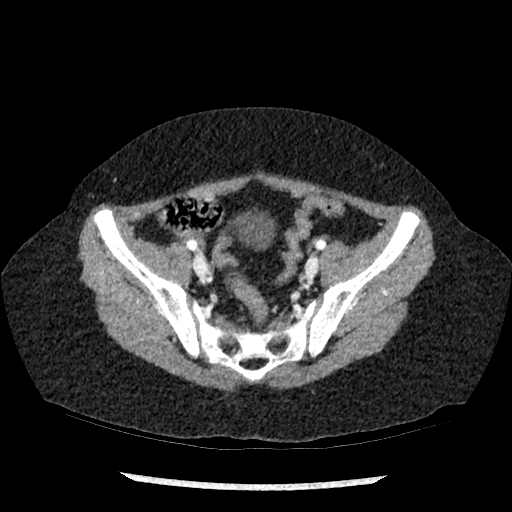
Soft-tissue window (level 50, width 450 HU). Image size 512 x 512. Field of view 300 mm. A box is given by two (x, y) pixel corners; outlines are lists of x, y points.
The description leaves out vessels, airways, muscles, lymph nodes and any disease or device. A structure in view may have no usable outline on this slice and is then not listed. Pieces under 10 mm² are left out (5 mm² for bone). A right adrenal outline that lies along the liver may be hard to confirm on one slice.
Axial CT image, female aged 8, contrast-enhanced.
Outlined structures:
| Label | Position |
|---|---|
| Large bowel | outline (181, 195) (217, 198) (225, 209) (226, 219) (234, 211) (241, 209) (229, 228) (229, 235) (235, 242) (230, 249) (241, 263) (237, 267) (254, 279) (267, 306) (268, 319) (261, 327) (254, 325) (247, 308) (224, 288) (223, 270) (217, 270) (212, 261) (212, 249) (224, 224) (213, 231) (178, 234) (158, 222) (158, 210); outline (310, 193) (323, 194) (339, 200) (347, 206) (348, 211) (340, 217) (317, 218) (313, 222) (311, 235) (300, 247) (304, 256) (297, 274) (286, 284) (273, 288) (270, 284) (272, 277) (283, 264) (279, 251) (286, 245) (284, 228) (294, 218) (294, 207) (298, 206) (305, 196) |
| Bladder | (230, 208)-(278, 249) |
| Gonads | (193, 232)-(206, 251); (305, 234)-(330, 254) |
| Bone | outline (104, 209) (111, 212) (120, 237) (137, 260) (159, 277) (178, 284) (185, 292) (186, 303) (195, 323) (199, 348) (197, 355) (191, 354) (184, 347) (150, 290) (106, 245) (94, 221) (94, 216); outline (313, 301) (316, 304) (312, 315) (306, 322) (306, 343) (301, 357) (282, 362) (268, 370) (260, 378) (253, 380) (229, 366) (218, 361) (213, 363) (209, 360) (201, 345) (199, 322) (193, 311) (194, 302) (204, 309) (208, 306) (211, 307) (209, 315) (204, 320) (223, 333) (217, 338) (217, 346) (228, 357) (232, 358) (242, 351) (236, 334) (262, 335) (270, 332) (275, 333) (266, 342) (265, 348) (277, 356) (288, 347) (291, 340) (289, 335) (284, 332) (300, 321) (301, 316) with a hole (252, 354) (264, 355) (270, 360) (259, 370) (245, 370) (238, 365) (237, 363) (242, 357); outline (403, 212) (412, 212) (419, 219) (405, 247) (385, 269) (368, 280) (358, 290) (322, 349) (313, 355) (308, 349) (310, 325) (323, 303) (325, 292) (331, 286) (355, 277) (373, 263) (388, 244) |
| Body surface (skin) | outline (244, 106) (310, 110) (359, 126) (411, 163) (442, 194) (468, 227) (510, 258) (510, 297) (489, 358) (465, 399) (405, 425) (305, 443) (281, 444) (153, 435) (74, 413) (51, 402) (41, 393) (24, 363) (10, 325) (1, 297) (1, 270) (36, 232) (64, 208) (78, 184) (92, 170) (134, 138) (179, 116) |